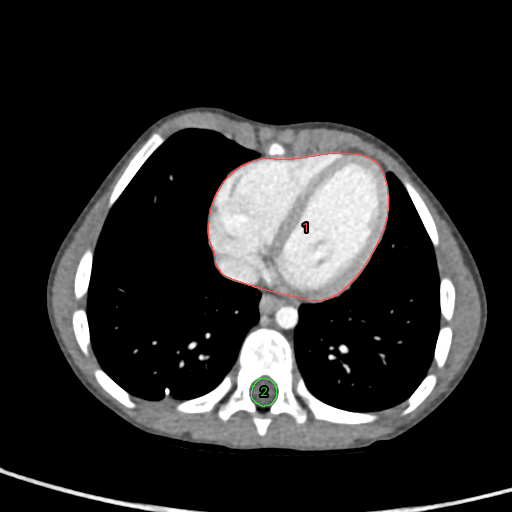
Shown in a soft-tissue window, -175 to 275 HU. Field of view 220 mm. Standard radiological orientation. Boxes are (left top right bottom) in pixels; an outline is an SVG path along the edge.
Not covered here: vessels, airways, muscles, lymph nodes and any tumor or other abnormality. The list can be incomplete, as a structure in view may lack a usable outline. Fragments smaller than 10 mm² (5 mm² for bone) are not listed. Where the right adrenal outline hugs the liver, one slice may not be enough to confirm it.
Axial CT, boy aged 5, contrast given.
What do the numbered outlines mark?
1: heart
2: spinal canal
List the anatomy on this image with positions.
Right lung: outline M191 129L216 132L255 153L254 157L227 171L215 188L205 215V239L216 272L230 282L259 293L257 320L247 328L235 360L212 389L194 397H177L166 386L162 397L148 399L117 383L98 360L88 322L92 266L108 215L132 179L171 136Z with a hole M191 339L200 343L195 350L188 352L185 346Z with a hole M178 348L186 358V365L180 370L177 368L179 357L175 354Z with a hole M199 351L212 355L206 372L203 371V363L197 360Z
Heart: outline M327 153L358 154L371 158L381 168L387 185L388 210L383 231L356 277L332 297L307 300L254 287L223 275L215 263L208 238L211 205L223 181L234 170L253 160L293 159Z
Spinal canal: (251 378 276 406)
Esophagus: (267 296 281 313)
Left lung: outline M389 173L405 189L433 248L439 277V328L427 371L408 397L384 409L350 411L322 401L308 388L296 361L294 333L303 304H318L339 297L351 287L372 258L388 223Z
Skeleton: (73 311 89 353); (74 252 91 297); (95 370 133 407); outline M155 134L161 138V142L148 155L118 196L111 203L110 198L112 192L126 168L136 154Z; outline M227 377L230 380L229 388L208 411L192 413L183 412L178 409V407L181 404L204 396L213 391Z; outline M263 328L278 332L289 345L291 392L300 411L305 415L301 423L290 413L274 414L271 412L279 391L276 382L267 374L256 378L249 386V398L254 405V411L239 409L225 420L219 415L238 388L240 356L246 339L253 332Z; (254 418 270 435); (269 144 283 154); outline M300 380L302 381L305 389L309 394L320 402L339 410L373 416V419L362 423L346 424L317 418L309 405L308 399L298 392L297 387Z; (404 375 435 413); outline M406 184H409L415 190L430 213L436 227L438 238L437 243H434L430 237L412 200Z; (435 327 451 366); (440 279 454 319)
Outer skin contour: outline M199 108L220 109L276 124L332 122L365 131L393 149L447 213L479 272L485 295L486 320L480 344L464 375L445 399L417 423L383 441L337 453L233 449L191 443L156 435L133 425L97 398L74 372L57 342L48 314V278L55 256L79 215L131 147L161 120Z